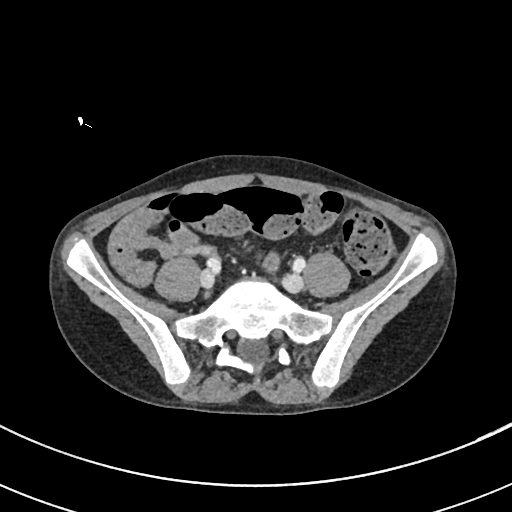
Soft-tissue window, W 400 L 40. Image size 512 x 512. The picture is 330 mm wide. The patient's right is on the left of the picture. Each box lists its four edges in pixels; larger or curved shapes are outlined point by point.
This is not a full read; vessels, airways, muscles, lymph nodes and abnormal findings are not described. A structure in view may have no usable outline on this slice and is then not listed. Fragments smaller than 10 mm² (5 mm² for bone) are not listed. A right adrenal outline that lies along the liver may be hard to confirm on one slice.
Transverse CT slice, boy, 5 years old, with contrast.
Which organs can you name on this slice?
Small intestine and large intestine.
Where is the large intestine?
Outline (242, 185) (266, 185) (302, 197) (332, 189) (343, 194) (345, 203) (336, 220) (321, 233) (312, 235) (300, 226) (280, 239) (270, 239) (253, 231) (237, 236) (202, 233) (169, 212) (168, 206) (178, 194); outline (206, 244) (211, 244) (216, 247) (217, 252) (221, 258) (221, 261) (204, 254) (198, 254) (194, 256) (182, 254) (182, 251) (186, 248); left=262, top=250, right=280, bottom=273; outline (353, 208) (363, 208) (381, 216) (389, 228) (396, 247) (396, 253) (377, 273) (371, 276) (359, 275) (348, 263) (344, 253) (341, 227) (345, 215).
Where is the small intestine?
Outline (171, 192) (177, 192) (167, 204) (164, 219) (148, 229) (147, 233) (170, 243) (166, 223) (172, 219) (196, 234) (200, 241) (184, 247) (177, 255) (168, 258) (164, 258) (156, 248) (143, 248) (137, 251) (136, 256) (140, 260) (156, 262) (151, 282) (145, 287) (138, 287) (121, 277) (111, 266) (107, 252) (108, 238) (115, 225) (127, 214) (152, 198).
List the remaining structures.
- Bones: outline (80, 240) (85, 241) (103, 272) (124, 297) (165, 323) (189, 369) (189, 374) (184, 381) (169, 383) (165, 378) (156, 348) (136, 317) (107, 292) (68, 265) (67, 259) (70, 251); outline (249, 281) (267, 283) (301, 308) (330, 316) (329, 331) (305, 343) (294, 340) (281, 328) (275, 327) (258, 338) (244, 337) (230, 328) (221, 335) (221, 345) (210, 346) (197, 339) (178, 335) (177, 321) (204, 312) (230, 287); outline (223, 348) (227, 349) (228, 354) (230, 356) (237, 357) (243, 363) (249, 364) (252, 367) (252, 371) (250, 372) (245, 369) (231, 365) (218, 364) (216, 362) (217, 357); left=279, top=348, right=289, bottom=363; outline (419, 234) (423, 234) (433, 244) (437, 256) (436, 262) (402, 284) (365, 317) (343, 357) (336, 383) (331, 387) (318, 386) (313, 380) (312, 373) (343, 315) (368, 302) (386, 287) (401, 267)
- Skin surface: outline (228, 154) (289, 157) (323, 166) (421, 208) (442, 226) (455, 258) (457, 279) (453, 307) (437, 349) (408, 381) (382, 397) (348, 408) (288, 415) (213, 413) (161, 407) (129, 397) (100, 380) (74, 355) (56, 323) (48, 287) (52, 249) (63, 228) (89, 208) (168, 170) (203, 158)